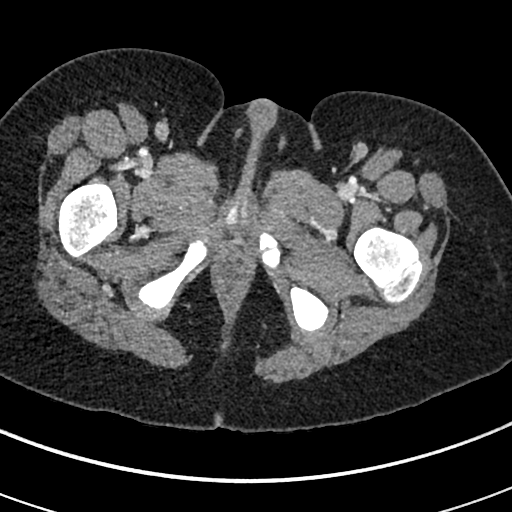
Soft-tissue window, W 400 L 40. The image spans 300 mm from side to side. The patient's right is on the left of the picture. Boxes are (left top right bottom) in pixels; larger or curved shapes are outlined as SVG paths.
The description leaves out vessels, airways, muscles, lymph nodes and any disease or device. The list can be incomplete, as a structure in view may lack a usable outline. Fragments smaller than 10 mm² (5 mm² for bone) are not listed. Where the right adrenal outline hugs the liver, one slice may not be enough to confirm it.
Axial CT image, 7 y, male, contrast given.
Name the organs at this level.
Right proximal femur, rectum and left proximal femur.
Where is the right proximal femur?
Outline M89 184H105L110 188L116 206V226L83 255L73 256L65 249L60 237V206L68 194Z.
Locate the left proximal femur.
Outline M376 227L408 239L415 246L420 260L419 277L413 289L398 302H391L385 298L383 290L359 266L353 255L358 238L365 231Z.
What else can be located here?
- Rectum: (218 262 245 303)
- Other bones: outline M198 240L205 248V255L183 277L171 299L160 308L151 307L144 303L139 297L140 290L146 284L175 270L184 260L190 244Z; (260 233 279 267); (290 287 327 330)
- Skin surface: outline M113 48L159 50L193 60L216 78L225 96L235 103L264 99L305 113L332 94L363 90L409 98L456 121L482 148L510 187V365L386 417L344 427L295 433L163 429L110 413L75 409L1 381V114L33 84L61 64L84 54Z